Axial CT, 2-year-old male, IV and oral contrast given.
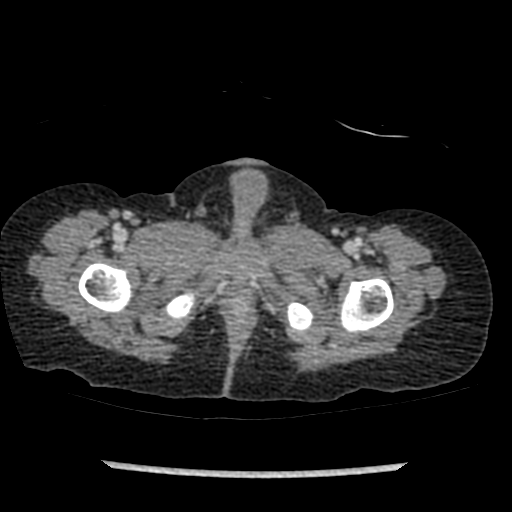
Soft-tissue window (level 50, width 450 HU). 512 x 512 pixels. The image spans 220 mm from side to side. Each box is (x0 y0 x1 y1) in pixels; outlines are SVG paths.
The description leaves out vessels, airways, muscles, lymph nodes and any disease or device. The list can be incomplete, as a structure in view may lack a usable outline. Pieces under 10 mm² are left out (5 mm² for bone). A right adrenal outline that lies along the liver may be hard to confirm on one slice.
Structures:
Right proximal femur: outline M97 262L127 272L130 295L123 310L118 312L104 311L89 303L79 293L78 281L82 272L89 265Z. The left proximal femur is at outline M355 279H376L387 282L393 293V307L391 315L381 323L365 331L351 333L342 325L341 309L348 287Z. Other bones at (167 294 193 317); (288 302 312 330). Outer skin contour at outline M240 158L260 160L288 172L341 210L358 213L422 210L448 220L463 231L484 260L492 292L489 330L474 365L458 379L438 387L408 392L362 391L328 402L303 403L164 398L100 387L66 372L38 369L24 359L1 303L4 299L0 271L1 224L19 206L41 192L73 183H93L125 193L160 192L198 170Z.